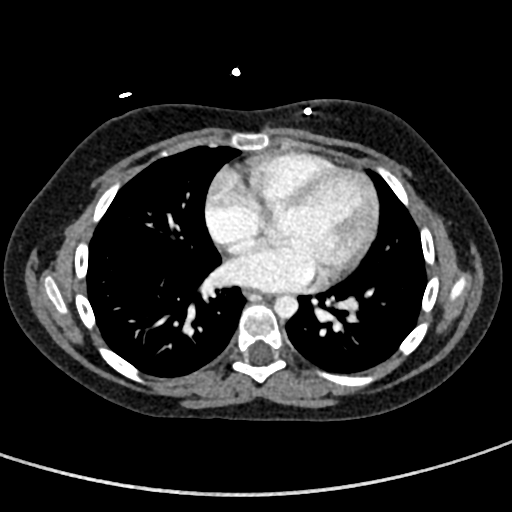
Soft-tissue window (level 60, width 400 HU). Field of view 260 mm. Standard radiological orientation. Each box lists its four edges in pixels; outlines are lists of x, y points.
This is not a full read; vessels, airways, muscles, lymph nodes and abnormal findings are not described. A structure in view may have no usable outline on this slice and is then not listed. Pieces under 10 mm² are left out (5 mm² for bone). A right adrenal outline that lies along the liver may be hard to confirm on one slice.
CT, axial slice, girl aged 5, with contrast.
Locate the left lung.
Outline (375, 177) (381, 178) (391, 189) (419, 233) (426, 278) (421, 305) (415, 325) (386, 359) (359, 371) (329, 371) (298, 351) (288, 337) (286, 324) (298, 311) (303, 298) (308, 300) (321, 325) (318, 333) (322, 337) (329, 330) (336, 333) (343, 330) (344, 320) (335, 311) (343, 311) (347, 323) (358, 321) (360, 303) (355, 297) (337, 300) (331, 295) (321, 301) (320, 295) (358, 267) (376, 238) (380, 201) (373, 181).
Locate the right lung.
Outline (198, 146) (223, 146) (239, 153) (215, 173) (205, 194) (203, 218) (221, 260) (195, 293) (207, 303) (223, 289) (237, 287) (244, 303) (233, 333) (217, 355) (189, 373) (159, 376) (133, 365) (104, 339) (88, 298) (89, 247) (98, 224) (121, 188) (157, 160) with a hole (168, 213) (179, 226) (178, 230) (169, 227) with a hole (192, 301) (196, 305) (196, 329) (188, 337) (181, 332) (181, 326) (187, 306).
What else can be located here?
- Heart: outline (292, 145) (323, 150) (352, 162) (370, 180) (378, 204) (374, 237) (356, 266) (337, 283) (308, 294) (270, 292) (242, 281) (218, 252) (205, 219) (209, 188) (224, 166) (247, 154)
- Esophagus: left=242, top=287, right=271, bottom=301
- Spinal canal: outline (260, 341) (269, 346) (271, 350) (271, 358) (264, 363) (253, 363) (248, 356) (248, 351) (252, 344)
- Skeleton: left=46, top=277, right=66, bottom=312; left=75, top=244, right=87, bottom=277; outline (78, 295) (83, 296) (88, 301) (91, 307) (94, 317) (94, 321) (91, 327) (88, 327) (80, 317) (76, 305) (76, 297); left=93, top=185, right=118, bottom=220; outline (101, 348) (109, 350) (129, 363) (136, 370) (136, 375) (140, 381) (124, 375) (111, 366) (103, 357) (100, 351); outline (237, 134) (263, 134) (267, 137) (267, 144) (259, 149) (245, 149) (238, 147) (232, 142) (233, 137); outline (278, 360) (283, 361) (285, 365) (269, 374) (261, 382) (256, 380) (249, 374) (238, 371) (233, 367) (233, 365) (236, 362) (246, 363) (253, 367) (261, 367) (268, 366); outline (258, 305) (264, 306) (273, 314) (277, 325) (277, 330) (280, 334) (280, 345) (277, 348) (274, 348) (269, 343) (260, 338) (256, 339) (245, 350) (242, 351) (239, 347) (238, 340) (240, 334) (241, 318) (245, 310) (252, 306); left=322, top=373, right=371, bottom=385; outline (379, 169) (383, 169) (388, 172) (395, 177) (401, 184) (407, 197) (406, 204) (398, 197) (382, 176); outline (421, 324) (426, 325) (425, 333) (415, 348) (406, 354) (400, 348) (400, 346) (407, 336); left=421, top=229, right=434, bottom=263; left=422, top=278, right=438, bottom=311; left=451, top=278, right=464, bottom=298
- Outer skin contour: outline (314, 99) (364, 102) (404, 120) (468, 190) (493, 232) (502, 276) (497, 308) (476, 348) (451, 376) (406, 405) (361, 419) (307, 422) (167, 418) (138, 413) (97, 395) (60, 370) (38, 350) (19, 326) (1, 289) (1, 257) (26, 207) (82, 140) (114, 116) (144, 106) (197, 104) (247, 110)